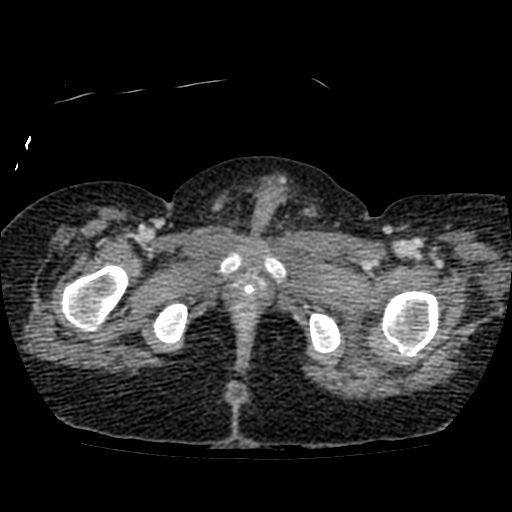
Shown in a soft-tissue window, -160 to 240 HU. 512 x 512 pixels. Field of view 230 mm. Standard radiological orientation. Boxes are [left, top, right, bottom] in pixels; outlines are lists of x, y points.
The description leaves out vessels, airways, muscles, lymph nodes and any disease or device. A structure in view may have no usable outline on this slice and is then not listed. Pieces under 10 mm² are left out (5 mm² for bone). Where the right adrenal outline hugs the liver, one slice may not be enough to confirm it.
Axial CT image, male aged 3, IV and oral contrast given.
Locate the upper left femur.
Outline 410,291 426,292 436,298 437,329 432,339 423,348 411,356 403,356 400,354 398,347 384,334 382,319 389,301 400,293; area 5.8 cm².
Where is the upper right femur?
Outline 108,265 117,266 127,274 126,286 118,302 100,324 91,331 84,331 65,318 62,310 64,291 76,280; area 5.9 cm².
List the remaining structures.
Remaining bones: [154, 304, 187, 342]; [222, 254, 239, 273]; [266, 259, 286, 281]; [309, 313, 339, 352]
Body surface (skin): outline 246,156 276,156 311,165 373,208 382,208 415,195 471,192 495,196 510,210 510,303 483,371 458,411 443,427 412,439 334,449 222,451 107,437 70,425 48,404 24,363 1,302 1,227 34,201 67,186 117,181 164,194 210,166